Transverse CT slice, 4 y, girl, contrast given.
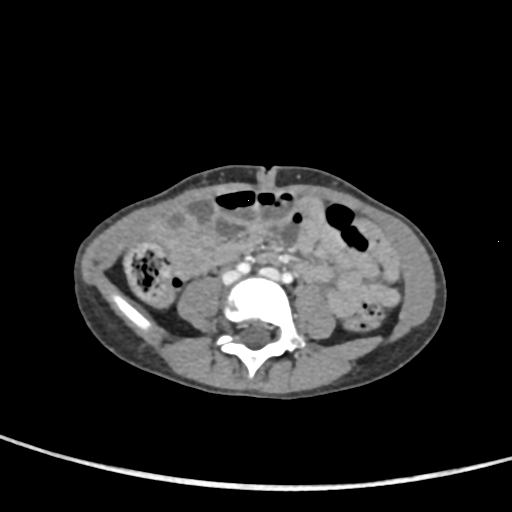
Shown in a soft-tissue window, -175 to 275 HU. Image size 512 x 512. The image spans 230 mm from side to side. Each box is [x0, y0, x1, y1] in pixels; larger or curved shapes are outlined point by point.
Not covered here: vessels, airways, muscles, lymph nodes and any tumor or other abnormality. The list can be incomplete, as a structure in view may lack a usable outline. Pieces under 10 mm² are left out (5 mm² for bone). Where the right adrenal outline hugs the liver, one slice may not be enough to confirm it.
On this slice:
The small bowel is at outline 250,188 292,191 319,200 323,206 324,222 355,253 365,253 371,244 371,239 356,219 364,217 373,221 397,257 399,303 387,307 378,301 362,300 351,315 338,316 328,304 323,288 296,270 293,265 297,258 295,252 274,241 258,245 235,262 207,274 183,277 165,245 145,231 156,217 175,206. The large bowel is at outline 146,235 156,239 163,246 171,259 175,272 184,281 182,288 166,309 154,307 137,297 124,273 123,258 126,247 135,238; outline 329,203 342,204 351,208 355,212 355,217 353,221 369,241 369,245 365,251 360,252 350,248 345,243 338,231 327,223 325,219 325,209; outline 364,302 376,303 382,307 384,311 383,323 376,329 367,332 353,332 347,330 344,327 343,322 347,318 351,318 356,313 360,305. Bone: [114, 296, 149, 328]; outline 250,279 268,280 283,290 295,332 304,343 302,347 286,349 279,355 268,357 251,377 243,361 236,354 223,351 221,348 223,345 217,342 222,336 228,335 233,343 242,344 250,350 259,350 280,338 281,328 271,322 259,318 233,321 226,316 226,308 231,311 237,309 234,303 228,300 232,289. Body surface (skin) at outline 229,165 318,169 344,180 413,223 433,248 445,281 443,315 424,348 394,372 370,383 291,399 203,391 140,369 108,350 89,329 76,300 74,263 80,245 98,224 118,210 189,176.